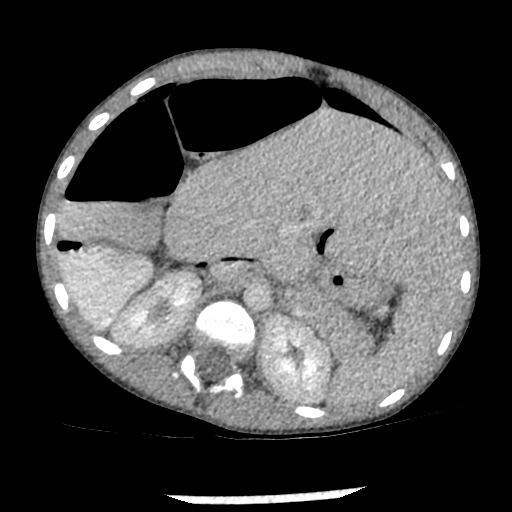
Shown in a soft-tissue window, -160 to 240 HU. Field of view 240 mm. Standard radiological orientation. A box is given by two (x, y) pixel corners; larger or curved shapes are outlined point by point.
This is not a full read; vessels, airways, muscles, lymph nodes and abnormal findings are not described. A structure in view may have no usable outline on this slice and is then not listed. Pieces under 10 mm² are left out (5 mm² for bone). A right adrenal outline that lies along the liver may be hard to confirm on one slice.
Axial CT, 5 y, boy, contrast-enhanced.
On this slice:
Large bowel: outline (272, 74) (309, 76) (321, 89) (321, 105) (287, 127) (253, 143) (212, 157) (189, 158) (179, 184) (164, 205) (159, 240) (150, 256) (153, 266) (151, 280) (128, 300) (105, 329) (91, 328) (70, 297) (55, 247) (60, 199) (84, 151) (114, 116) (158, 84) (193, 77); area 65.1 cm²
Right kidney: outline (179, 271) (188, 271) (196, 275) (202, 289) (181, 327) (167, 340) (152, 346) (131, 346) (114, 340) (110, 335) (110, 328) (130, 301) (162, 277); area 9.6 cm²
Liver: outline (322, 110) (370, 122) (402, 137) (427, 160) (451, 194) (460, 238) (459, 288) (447, 326) (433, 345) (429, 311) (416, 291) (387, 279) (348, 273) (330, 264) (327, 246) (337, 230) (331, 225) (320, 225) (313, 230) (310, 265) (302, 277) (293, 281) (278, 279) (256, 255) (234, 253) (185, 260) (175, 257) (166, 245) (165, 223) (172, 204) (183, 184) (197, 169) (270, 138); area 82.7 cm²
Vertebral canal: (196, 346)-(229, 378)
Right adrenal: (203, 275)-(209, 289)
Left kidney: outline (272, 313) (283, 314) (299, 321) (326, 346) (330, 357) (330, 378) (320, 400) (302, 402) (290, 399) (278, 392) (267, 380) (262, 368) (261, 345) (265, 321); area 10.6 cm²
Pancreas: outline (303, 282) (309, 282) (316, 286) (329, 299) (361, 322) (375, 343) (370, 353) (351, 355) (340, 361) (334, 358) (326, 341) (307, 321) (304, 311) (293, 301) (297, 286); area 6.9 cm²
Stomach: (322, 269)-(393, 310); area 4.4 cm²
Spleen: outline (408, 292) (421, 298) (429, 321) (429, 342) (420, 365) (408, 379) (378, 397) (356, 403) (328, 404) (327, 395) (340, 364) (353, 357) (375, 355) (395, 336) (394, 310) (399, 299); area 12.1 cm²
Bone: (44, 214)-(55, 243); (54, 283)-(68, 309); (57, 156)-(74, 178); (89, 113)-(109, 129); (93, 336)-(120, 354); (131, 78)-(154, 95); (181, 355)-(199, 390); (196, 302)-(254, 346); (211, 374)-(241, 397); (296, 406)-(323, 418); (380, 389)-(404, 406); (438, 332)-(451, 354); (441, 162)-(454, 179); (459, 216)-(469, 236); (461, 271)-(470, 292)
Body surface (skin): outline (210, 48) (276, 50) (375, 80) (408, 99) (430, 117) (459, 159) (471, 194) (479, 237) (479, 281) (473, 311) (463, 337) (442, 371) (417, 398) (390, 417) (329, 433) (255, 435) (224, 429) (147, 401) (110, 380) (74, 347) (50, 311) (38, 275) (36, 229) (41, 199) (62, 150) (83, 120) (136, 75) (172, 56)